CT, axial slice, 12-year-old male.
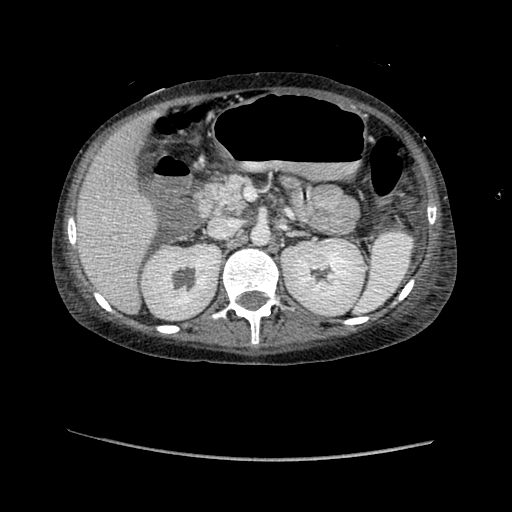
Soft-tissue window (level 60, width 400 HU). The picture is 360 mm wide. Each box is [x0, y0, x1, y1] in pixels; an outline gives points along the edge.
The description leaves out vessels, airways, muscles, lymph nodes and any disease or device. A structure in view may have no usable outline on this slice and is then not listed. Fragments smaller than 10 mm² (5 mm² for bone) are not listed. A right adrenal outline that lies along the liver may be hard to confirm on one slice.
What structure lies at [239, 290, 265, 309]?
Spinal canal.
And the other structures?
Liver: outline 159,108 162,110 150,124 136,159 137,186 153,208 157,225 137,272 140,308 129,315 116,308 86,275 78,250 78,197 88,168 102,144 127,122
Right kidney: outline 168,244 184,247 213,244 221,252 217,286 211,301 200,312 185,320 171,321 154,316 148,309 140,288 140,276 146,261 154,252
Large intestine: outline 164,154 184,160 194,172 189,195 191,208 199,225 178,242 167,242 160,236 156,208 142,187 152,162; outline 203,101 209,103 212,109 211,116 205,121 186,131 168,137 161,137 154,132 154,122 160,116; [368, 135, 404, 215]
Duodenum: [194, 189, 214, 218]
Pancreas: [209, 173, 251, 211]
Stomach: outline 275,91 328,98 356,108 367,116 365,154 352,178 311,181 281,170 236,171 222,163 211,134 214,117 231,104
Small intestine: outline 279,173 293,176 313,186 335,184 345,194 353,196 360,207 360,217 355,228 343,235 330,236 317,233 302,225 296,218 277,177
Left kidney: outline 334,237 351,242 359,250 365,276 353,305 344,313 326,316 311,311 287,290 280,254 287,246 296,242
Spleen: outline 385,230 404,232 413,238 406,272 395,290 380,306 370,311 353,314 351,312 368,283 372,243 377,235
Skeleton: [68, 218, 76, 243]; [95, 293, 110, 311]; [158, 325, 178, 333]; [212, 309, 226, 318]; outline 248,248 266,254 273,261 278,272 272,297 263,291 253,289 242,292 233,301 247,310 255,311 270,300 275,300 270,306 269,315 261,316 259,319 257,343 252,342 250,322 245,317 237,315 235,310 229,307 231,301 223,281 224,267 229,258 236,252; [345, 316, 367, 324]; [399, 280, 413, 299]; [428, 207, 435, 223]
Outer skin contour: outline 254,72 303,72 362,90 392,108 427,144 447,191 457,269 453,288 444,306 431,323 415,335 367,353 313,363 239,365 181,361 147,355 109,341 80,324 67,309 52,269 52,232 64,181 84,143 110,117 156,90 194,80